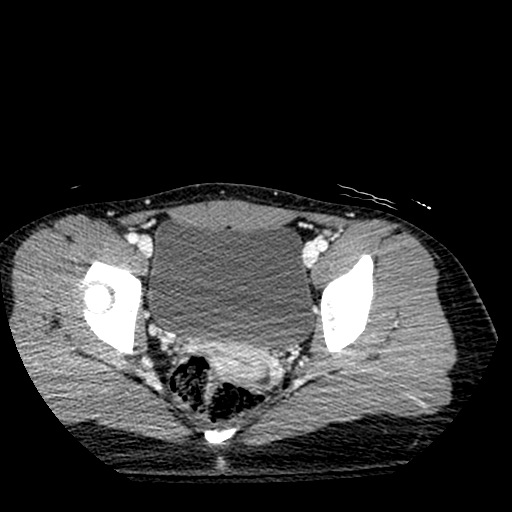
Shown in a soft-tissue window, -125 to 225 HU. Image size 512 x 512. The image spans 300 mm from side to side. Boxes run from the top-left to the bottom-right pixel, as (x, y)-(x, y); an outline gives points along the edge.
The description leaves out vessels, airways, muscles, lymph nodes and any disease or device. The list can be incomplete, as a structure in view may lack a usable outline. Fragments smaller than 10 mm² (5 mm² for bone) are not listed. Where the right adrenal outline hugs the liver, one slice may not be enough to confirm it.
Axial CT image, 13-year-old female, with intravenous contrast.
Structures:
[{"structure": "urinary bladder", "location": ["outline (166, 220) (232, 233) (269, 227) (285, 227) (294, 231) (301, 243) (301, 259) (313, 314) (313, 327) (307, 337) (274, 349) (269, 345) (238, 339) (184, 339) (158, 325) (150, 308) (150, 282) (155, 234)"]},
{"structure": "rectum", "location": ["outline (194, 353) (203, 354) (209, 359) (212, 372) (217, 378) (257, 388) (266, 396) (265, 402) (246, 417) (230, 425) (213, 427) (199, 421) (173, 400) (166, 383) (167, 373) (172, 366) (186, 355)"]},
{"structure": "uterus and cervix", "location": ["outline (198, 340) (233, 340) (281, 351) (287, 366) (285, 376) (280, 383) (269, 388) (218, 377) (214, 373) (211, 359) (205, 353) (181, 354) (179, 352) (179, 346) (182, 343)"]},
{"structure": "right femoral head", "location": ["(83, 283)-(111, 313)"]},
{"structure": "other bones", "location": ["outline (95, 261) (128, 270) (141, 285) (131, 353) (120, 352) (100, 339) (90, 328) (83, 314) (85, 309) (94, 314) (102, 314) (112, 305) (111, 291) (104, 283) (93, 282) (86, 286) (82, 283) (87, 271)", "(205, 429)-(234, 443)", "outline (365, 254) (371, 258) (373, 265) (373, 294) (365, 327) (341, 351) (331, 352) (325, 343) (321, 321) (323, 291) (332, 281) (347, 273)"]},
{"structure": "outer skin contour", "location": ["outline (200, 182) (254, 184) (318, 200) (382, 210) (430, 234) (462, 264) (487, 309) (497, 339) (485, 369) (461, 408) (445, 428) (406, 463) (384, 475) (318, 481) (135, 481) (85, 447) (48, 406) (28, 373) (8, 322) (1, 289) (1, 241) (21, 226) (69, 206) (123, 201)"]}]